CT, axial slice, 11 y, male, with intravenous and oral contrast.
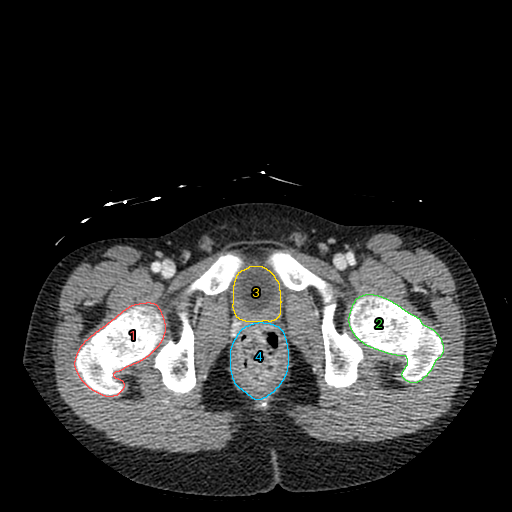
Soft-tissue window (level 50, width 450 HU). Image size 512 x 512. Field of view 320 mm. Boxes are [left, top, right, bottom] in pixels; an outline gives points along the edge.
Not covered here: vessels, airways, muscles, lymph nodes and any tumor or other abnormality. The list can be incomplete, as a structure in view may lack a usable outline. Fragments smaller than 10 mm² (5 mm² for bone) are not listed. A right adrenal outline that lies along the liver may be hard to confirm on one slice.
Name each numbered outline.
1: right proximal femur
2: left proximal femur
3: urinary bladder
4: rectum
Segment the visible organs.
Right proximal femur: outline 146,302 156,304 163,316 165,332 161,342 148,356 113,374 124,383 123,389 117,395 105,396 92,390 81,380 74,366 80,346 123,310
Rectum: outline 258,322 273,324 283,331 288,349 288,365 279,386 266,397 254,399 234,383 230,370 230,349 242,328
Urinary bladder: outline 249,266 262,266 266,268 274,275 279,283 280,314 274,320 245,321 236,317 234,313 232,307 234,281 238,272
Left proximal femur: outline 365,294 378,295 392,301 419,318 441,338 443,352 421,380 409,382 402,377 401,373 407,364 404,355 370,347 352,332 348,322 352,304 356,298
Other bones: outline 181,314 185,315 194,336 193,365 196,381 195,385 189,391 178,393 165,385 162,380 161,372 154,366 156,363 155,358 161,349 169,341 176,344 180,340 184,325; outline 228,254 237,257 240,261 240,264 229,282 228,286 224,290 216,294 207,294 203,290 198,288 196,288 193,291 193,293 190,293 189,289 192,284 206,272 221,256 225,256; outline 277,253 288,254 307,270 325,283 327,283 332,293 330,299 326,301 323,293 315,285 312,284 308,284 300,290 291,289 285,285 272,263 271,258 274,254; outline 331,304 335,305 332,316 334,329 340,335 346,333 360,347 363,355 357,365 357,377 355,381 344,387 328,385 324,375 326,372 326,360 321,327 324,319 325,307
Outer skin contour: outline 250,202 285,204 350,226 399,224 423,228 443,238 459,253 479,286 494,333 493,348 479,379 457,412 431,441 378,479 330,491 299,493 274,489 239,497 190,495 151,487 120,472 80,441 48,404 26,367 24,348 36,299 46,278 68,254 100,240 159,236 217,208